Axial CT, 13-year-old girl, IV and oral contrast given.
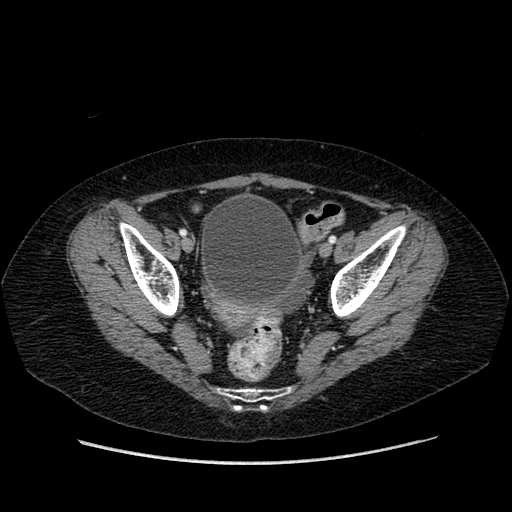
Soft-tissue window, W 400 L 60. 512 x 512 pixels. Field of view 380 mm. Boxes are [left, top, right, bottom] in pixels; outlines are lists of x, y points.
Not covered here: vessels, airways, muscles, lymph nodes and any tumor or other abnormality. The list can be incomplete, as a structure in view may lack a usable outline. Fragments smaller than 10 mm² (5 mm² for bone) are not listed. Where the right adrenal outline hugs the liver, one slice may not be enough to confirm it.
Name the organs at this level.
Large intestine and urinary bladder.
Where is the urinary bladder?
Outline 241,194 260,196 277,205 293,228 299,252 295,272 280,290 250,300 230,297 212,286 202,261 202,230 208,216 219,204.
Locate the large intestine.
At [188, 197, 204, 215]; outline 266,315 274,316 280,322 279,329 283,339 283,350 279,362 265,378 259,381 240,379 228,367 228,350 233,343 247,334 253,322 259,316; [296, 199, 346, 245].
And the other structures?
- Bones: outline 123,223 135,228 175,270 179,284 179,296 176,310 171,315 161,312 154,306 137,284 128,261 120,228; outline 284,386 288,386 291,388 291,390 285,395 278,396 273,399 264,398 258,402 243,401 239,398 220,395 216,391 217,388 232,388 235,390 259,390 262,388 276,389; [234, 406, 240, 409]; [260, 406, 265, 409]; outline 400,226 404,228 403,236 377,285 360,306 347,315 339,316 334,311 331,301 331,285 336,274 381,237
- Skin surface: outline 216,138 290,138 348,146 403,168 450,201 488,245 508,290 499,332 483,367 420,401 363,425 302,439 266,439 252,443 180,439 126,427 84,409 33,376 24,363 12,332 2,297 1,277 34,223 59,197 99,172 158,150